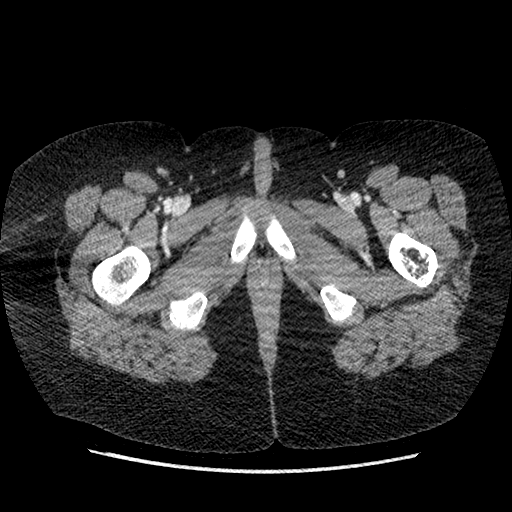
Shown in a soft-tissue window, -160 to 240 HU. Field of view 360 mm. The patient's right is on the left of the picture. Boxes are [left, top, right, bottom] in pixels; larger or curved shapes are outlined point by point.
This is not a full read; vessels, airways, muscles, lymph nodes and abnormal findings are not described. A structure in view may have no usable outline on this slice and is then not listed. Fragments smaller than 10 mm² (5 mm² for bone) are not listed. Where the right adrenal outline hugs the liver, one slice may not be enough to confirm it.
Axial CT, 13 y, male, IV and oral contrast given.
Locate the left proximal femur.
Outline 397,234 404,234 433,251 436,259 436,267 427,285 422,286 407,279 398,272 390,261 390,244.
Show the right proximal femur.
Outline 129,247 140,250 146,256 149,273 146,279 126,299 114,304 106,301 97,293 93,286 93,273 100,263.
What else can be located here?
Other bones: outline 196,292 201,292 207,299 206,306 204,308 200,320 195,326 191,328 177,327 172,323 170,319 171,303 173,301 185,300; outline 245,217 253,226 255,238 253,244 245,257 240,261 234,261 232,259 231,249 237,231; outline 273,219 276,220 281,226 293,247 294,256 291,259 285,258 282,255 280,255 268,240 267,229; outline 329,285 333,285 338,291 348,296 351,296 355,299 355,303 351,309 350,315 342,320 335,320 330,315 320,295 320,292 323,287
Skin surface: outline 403,119 446,122 478,136 493,162 510,217 510,294 499,332 475,386 444,425 394,441 344,449 300,450 273,445 254,453 195,454 127,441 63,417 51,408 20,354 1,294 1,217 14,174 24,161 68,134 113,122 159,122 193,139 210,130 228,126 260,130 295,126 334,136 361,122